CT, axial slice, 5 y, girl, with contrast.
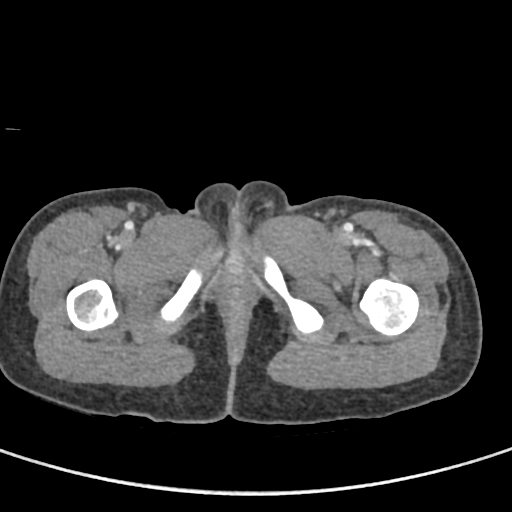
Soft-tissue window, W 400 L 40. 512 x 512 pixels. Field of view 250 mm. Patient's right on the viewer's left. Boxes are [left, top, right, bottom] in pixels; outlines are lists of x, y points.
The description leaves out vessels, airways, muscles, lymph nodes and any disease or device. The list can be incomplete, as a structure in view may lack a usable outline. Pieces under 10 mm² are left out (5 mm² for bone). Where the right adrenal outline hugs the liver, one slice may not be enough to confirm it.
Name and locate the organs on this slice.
| Organ or tissue | Where |
|---|---|
| Right proximal femur | [66, 279, 116, 330] |
| Rectum | [227, 285, 246, 306] |
| Left proximal femur | outline 376,279 384,279 406,285 417,296 417,315 412,324 399,334 387,335 381,333 371,325 368,315 360,308 359,303 362,297 371,282 |
| Other bones | outline 192,271 195,271 199,275 199,286 184,309 177,317 174,319 165,319 162,315 162,309 175,295 188,274; outline 268,258 273,260 277,265 287,292 293,298 303,301 311,306 319,314 322,319 322,323 318,329 310,332 304,332 297,327 287,302 266,279 265,270 266,260 |
| Skin surface | outline 249,182 273,184 300,201 341,195 385,200 413,208 438,223 463,254 479,298 481,349 477,365 466,384 443,399 383,417 312,425 259,425 235,420 188,425 79,413 33,397 1,377 1,263 24,225 37,211 63,196 104,188 141,188 182,207 215,184 |